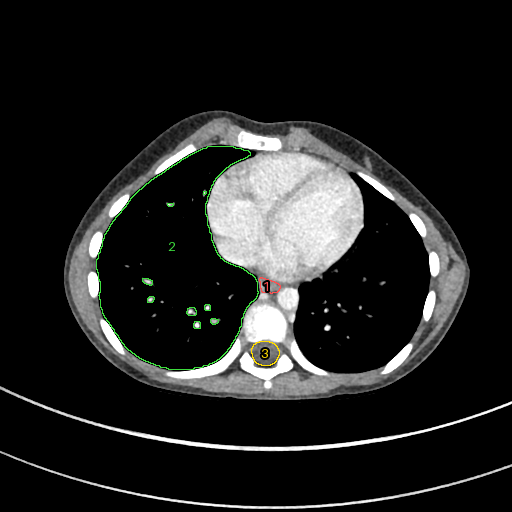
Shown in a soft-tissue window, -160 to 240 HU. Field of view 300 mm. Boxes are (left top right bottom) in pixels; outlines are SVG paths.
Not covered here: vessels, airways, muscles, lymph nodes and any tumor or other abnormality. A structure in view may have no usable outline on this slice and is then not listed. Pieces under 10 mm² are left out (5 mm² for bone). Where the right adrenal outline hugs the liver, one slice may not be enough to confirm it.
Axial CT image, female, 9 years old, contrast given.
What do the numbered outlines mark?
1: esophagus
2: right lung
3: spinal canal
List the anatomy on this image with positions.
[{"structure": "spinal canal", "location": ["(251 341 279 365)"]},
{"structure": "right lung", "location": ["outline M207 146H233L250 152L215 179L207 197L205 213L217 253L225 261L252 274L257 281L258 293L246 308L235 339L219 359L193 369H168L145 361L128 350L104 317L98 295L100 282L96 259L104 234L130 198L151 179Z"], "area": "80.3 cm²"},
{"structure": "left lung", "location": ["outline M355 178L366 182L407 216L427 253L429 283L413 334L386 363L365 371L337 372L319 367L306 357L294 335V322L300 302V286L335 271L364 227V200Z"], "area": "54.2 cm²"},
{"structure": "heart", "location": ["outline M274 151L303 152L330 160L348 173L362 197L361 228L346 251L321 273L296 282L278 281L253 273L243 265L222 257L214 243L208 218V197L218 177L243 160Z"], "area": "55.3 cm²"},
{"structure": "esophagus", "location": ["(259 277 280 293)"]},
{"structure": "left nipple region", "location": ["(362 153 372 170)"]},
{"structure": "bones", "location": ["(87 272 98 297)", "(89 232 101 256)", "outline M101 320L105 321L111 328L122 347L123 353H120L110 343L103 332L100 324Z", "(109 195 128 216)", "outline M189 145H192L195 149L184 155L163 170L156 173L157 168L162 163Z", "outline M237 340H239L240 344L239 352L223 370L208 376L196 378H177L168 375L169 372L196 370L218 362L229 352Z", "(238 131 281 150)", "outline M246 352L253 360V365L257 368H274L277 365L278 360L284 354L288 357L292 366L287 371L278 373L272 377L269 380L271 385L267 388L264 386V383L266 381L264 379L259 378L242 368L240 359Z", "(245 305 286 341)", "outline M293 341L295 342L304 358L315 367L324 371V375L314 373L304 368L295 359L290 349L291 343Z", "outline M359 173L365 174L380 183L393 196V199L386 196L375 188L366 181Z", "outline M408 344H411V349L405 359L391 371L387 373H382L387 364Z", "(410 214 426 236)", "(423 291 435 320)", "(429 252 439 275)"]},
{"structure": "skin surface", "location": ["outline M217 110L262 122L300 120L340 130L393 166L448 223L467 261V289L443 338L411 371L364 395L296 403L205 399L167 393L138 381L109 361L86 336L70 308L64 286L66 254L81 219L108 183L156 137L189 116Z"]}]